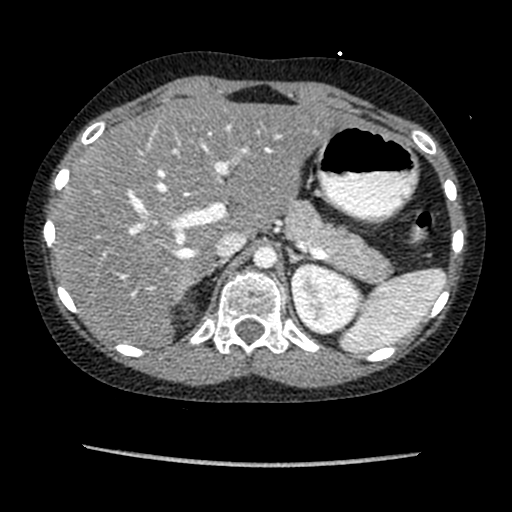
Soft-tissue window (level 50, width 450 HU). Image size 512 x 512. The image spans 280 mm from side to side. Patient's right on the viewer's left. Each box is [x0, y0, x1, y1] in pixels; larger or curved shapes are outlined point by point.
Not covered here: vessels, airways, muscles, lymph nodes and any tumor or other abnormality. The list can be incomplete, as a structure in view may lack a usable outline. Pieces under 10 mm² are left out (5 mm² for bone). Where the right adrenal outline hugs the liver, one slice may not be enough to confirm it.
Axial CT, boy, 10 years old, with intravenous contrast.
On this slice:
The vertebral canal is at [236, 320, 262, 341]. The liver is at outline 207,95 238,103 320,106 344,112 359,121 342,123 329,130 303,160 299,184 290,200 241,247 217,259 181,292 169,313 172,339 159,345 106,341 84,321 56,273 53,246 57,232 52,218 53,204 68,183 79,155 109,130 156,106. Spleen: outline 430,269 440,269 445,276 445,282 431,306 407,333 392,343 362,353 352,353 342,347 340,337 352,326 365,299 375,289 405,274. Stomach: outline 347,125 363,126 390,136 407,146 417,158 419,173 415,189 404,207 385,222 365,225 355,221 335,208 319,185 317,160 322,145 331,133. Pancreas at outline 295,201 308,202 328,223 368,243 389,263 390,271 387,277 378,283 359,279 292,243 284,233 284,222 288,207. Large bowel: [410, 207, 434, 248]. The left adrenal is at [285, 245, 311, 265]. Left kidney at outline 304,264 314,264 335,272 351,282 360,292 361,297 354,316 339,330 330,333 314,332 300,319 292,297 291,279 294,272. Bone: [44, 221, 55, 245]; [54, 169, 69, 189]; [58, 287, 76, 311]; [81, 122, 103, 144]; [116, 344, 142, 356]; outline 248,273 263,274 273,280 280,300 281,325 283,327 285,322 290,320 318,346 315,351 305,350 288,339 289,344 282,353 273,353 266,345 247,351 235,343 229,345 228,353 222,353 216,346 214,333 199,343 191,342 191,338 208,318 217,326 220,297 224,287 236,276 with a hole 248,318 259,321 265,328 262,336 249,347 234,331 237,324; [367, 347, 393, 361]; [413, 131, 435, 153]; [431, 292, 448, 316]; [444, 180, 456, 200]; [452, 230, 463, 252]. The body surface (skin) is at outline 194,51 272,59 327,57 364,63 406,83 438,116 477,186 485,219 485,244 477,286 461,324 443,352 419,374 377,393 327,401 180,401 135,394 102,383 76,366 53,340 38,310 24,256 24,214 36,172 66,126 113,79 148,60.